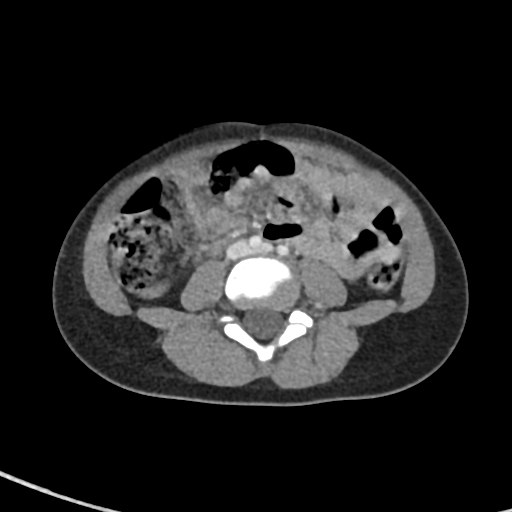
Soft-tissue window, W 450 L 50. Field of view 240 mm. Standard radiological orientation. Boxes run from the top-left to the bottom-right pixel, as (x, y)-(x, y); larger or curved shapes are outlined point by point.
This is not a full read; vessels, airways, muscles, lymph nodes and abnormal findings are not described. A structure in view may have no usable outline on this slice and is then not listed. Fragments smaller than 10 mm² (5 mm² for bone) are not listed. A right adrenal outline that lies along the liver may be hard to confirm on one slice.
CT, axial slice, 5 y, female, contrast given.
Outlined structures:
| Organ or tissue | Where |
|---|---|
| Large intestine | outline (156, 173) (164, 174) (177, 186) (197, 237) (166, 280) (142, 291) (131, 292) (116, 279) (105, 253) (104, 239) (117, 209) (135, 188); (366, 260)-(402, 290) |
| Small intestine | outline (258, 138) (290, 142) (325, 152) (366, 175) (391, 200) (399, 214) (407, 239) (406, 250) (388, 261) (373, 261) (362, 276) (345, 280) (330, 266) (299, 253) (290, 245) (265, 240) (258, 233) (251, 233) (241, 226) (230, 234) (223, 257) (208, 257) (198, 263) (188, 263) (186, 259) (200, 233) (182, 201) (180, 186) (166, 170) (198, 152) |
| Skeleton | outline (228, 323) (237, 324) (258, 345) (264, 348) (272, 345) (274, 348) (271, 357) (265, 360) (261, 360) (253, 349) (245, 346) (227, 335) (224, 331) (224, 327); (225, 258)-(288, 299); outline (296, 310) (303, 312) (307, 315) (311, 319) (312, 324) (309, 327) (307, 327) (305, 329) (305, 332) (300, 336) (290, 340) (287, 343) (279, 345) (278, 341) (281, 335) (290, 324) (289, 317) (292, 312) |
| Outer skin contour | outline (220, 121) (302, 122) (336, 130) (384, 157) (421, 191) (455, 242) (468, 288) (467, 314) (459, 339) (434, 372) (406, 389) (374, 398) (297, 406) (227, 405) (137, 393) (106, 380) (77, 357) (60, 332) (52, 300) (56, 261) (74, 219) (94, 192) (130, 160) (179, 132) |